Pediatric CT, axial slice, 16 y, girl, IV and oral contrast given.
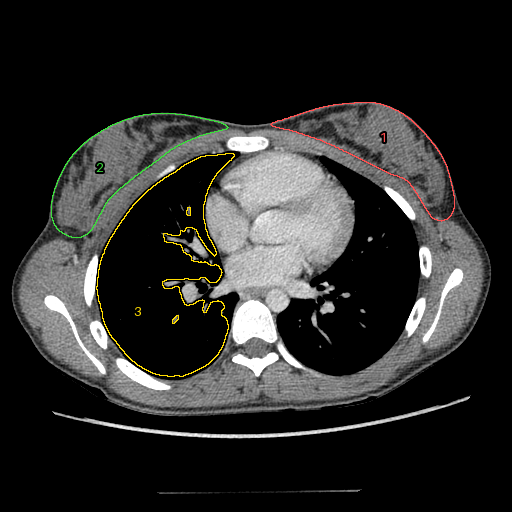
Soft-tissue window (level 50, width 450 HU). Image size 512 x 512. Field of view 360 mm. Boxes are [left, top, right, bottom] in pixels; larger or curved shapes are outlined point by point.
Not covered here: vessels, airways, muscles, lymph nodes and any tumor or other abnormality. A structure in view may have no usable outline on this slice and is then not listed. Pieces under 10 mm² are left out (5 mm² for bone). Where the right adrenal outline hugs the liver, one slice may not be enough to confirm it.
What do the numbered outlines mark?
1: left breast
2: right breast
3: right lung
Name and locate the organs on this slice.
Spinal canal: [245, 338, 266, 356]
Right lung: outline 225,153 233,153 234,156 212,180 203,205 205,228 216,254 214,256 206,248 191,227 181,230 179,235 163,234 165,241 180,244 192,260 218,265 221,275 216,282 201,277 167,279 162,284 165,288 178,286 187,305 204,300 204,312 210,302 221,301 224,305 221,314 228,324 227,333 218,354 205,366 183,376 155,374 132,361 104,324 96,289 100,260 121,220 148,189 200,156
Left lung: outline 326,161 335,162 366,179 399,208 413,231 419,268 413,303 395,340 366,366 344,373 328,373 299,359 287,346 278,327 281,313 298,304 310,303 310,323 327,340 327,334 318,323 319,318 332,314 340,299 351,295 348,291 336,291 333,283 321,277 348,247 356,224 355,200
Heart: outline 267,150 297,152 312,158 327,170 353,201 353,229 341,254 328,267 305,281 288,288 259,286 241,289 230,282 224,271 206,221 205,207 213,182 229,164
Esophagus: [255, 288, 265, 299]
Right breast: outline 151,113 185,114 218,121 228,127 176,146 136,175 107,201 87,234 71,237 59,231 51,217 52,195 72,154 108,126
Left breast: outline 354,102 375,102 398,110 435,145 447,166 454,195 454,208 447,219 432,218 403,178 319,139 270,124 315,108
Bones: outline 48,295 55,296 63,303 74,323 81,342 84,347 102,364 105,369 104,373 102,373 86,355 78,343 70,323 66,317 55,310 51,310 44,303 44,299; [83, 256, 97, 304]; [90, 321, 107, 348]; outline 120,358 126,360 151,378 169,386 169,388 158,390 149,388 134,381 117,366 116,362; [163, 166, 173, 173]; [228, 136, 267, 151]; [232, 300, 276, 343]; outline 270,352 276,354 278,358 274,362 264,367 257,376 247,366 236,363 232,360 232,358 238,354 251,359 256,357 262,358; outline 279,343 282,345 289,355 299,364 299,367 292,365 284,358 278,349; outline 387,187 397,192 409,204 415,215 413,218 409,217 388,194 385,189; outline 422,298 425,301 425,307 422,316 417,327 409,335 408,330 406,328 406,323 414,305 418,300; [419, 247, 432, 276]; outline 456,268 461,270 463,274 462,279 457,285 447,292 443,299 440,308 439,318 437,320 435,328 428,339 424,341 422,339 433,323 440,307 442,290 451,273
Skin surface: outline 346,102 375,102 395,108 428,135 445,161 463,213 485,248 490,266 487,295 472,329 450,354 395,389 349,405 222,415 154,415 123,407 64,374 40,354 15,312 12,285 20,262 48,219 58,176 82,143 111,124 141,114 175,112 235,124 265,124 313,108